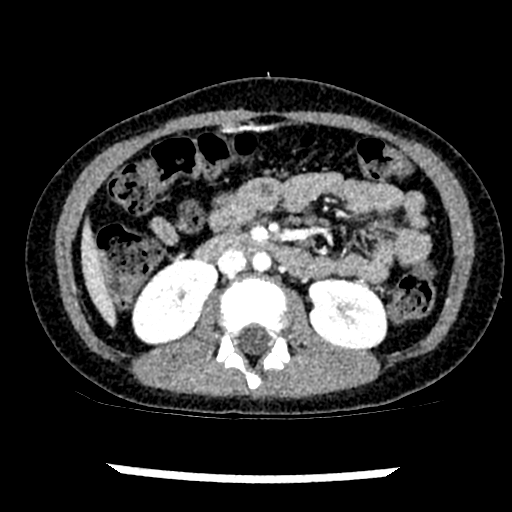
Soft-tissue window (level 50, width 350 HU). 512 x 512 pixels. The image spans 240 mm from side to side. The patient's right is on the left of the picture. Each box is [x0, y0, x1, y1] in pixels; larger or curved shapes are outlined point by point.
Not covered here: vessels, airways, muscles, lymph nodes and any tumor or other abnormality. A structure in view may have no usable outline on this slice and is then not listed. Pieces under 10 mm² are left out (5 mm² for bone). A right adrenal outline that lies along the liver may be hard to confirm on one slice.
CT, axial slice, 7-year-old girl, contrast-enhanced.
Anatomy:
| Structure | Location |
|---|---|
| Liver | outline 86,221 89,222 103,283 113,306 115,316 114,328 110,327 98,312 84,283 80,254 82,228 |
| Large intestine | outline 113,221 121,223 130,230 152,235 165,250 162,258 138,291 131,310 126,313 118,310 108,291 95,245 97,230; outline 206,130 227,137 237,132 253,132 258,137 257,149 247,162 241,164 234,161 225,173 212,181 204,177 189,179 179,176 166,193 140,215 129,214 120,203 108,197 106,181 124,164 147,159 154,142 170,136 194,137; [299, 132, 317, 147]; [355, 136, 415, 182]; [387, 260, 437, 327] |
| Right kidney | outline 187,260 204,262 217,271 216,283 203,303 199,317 190,330 180,337 162,343 143,340 137,335 133,324 133,312 140,294 161,270 |
| Small intestine | outline 334,171 342,173 345,178 390,183 404,193 409,189 419,190 425,198 424,212 430,223 427,229 432,239 429,254 407,268 400,267 396,258 388,277 380,283 370,283 354,275 332,274 314,279 310,275 298,277 288,272 275,257 284,246 300,247 333,259 353,251 369,257 378,240 392,235 404,221 403,207 391,215 348,212 342,200 331,193 323,193 299,212 287,211 279,205 270,213 262,213 252,225 244,225 240,231 213,233 206,223 199,235 189,237 183,234 176,246 166,245 149,228 150,220 158,215 173,221 176,205 181,200 193,198 208,207 217,191 233,188 251,178 265,175 283,182 303,172 |
| Duodenum | outline 242,233 248,233 256,241 271,242 279,247 279,251 272,255 266,250 246,252 239,248 232,247 222,251 214,263 203,261 194,257 194,252 203,243 214,236 219,234 |
| Spinal canal | [242, 331, 266, 354] |
| Left kidney | outline 323,280 351,282 377,296 386,313 385,335 377,345 364,349 335,345 326,341 314,329 310,321 314,303 309,290 314,283 |
| Bones | outline 250,278 263,280 278,287 284,296 285,308 280,316 281,326 274,333 257,322 250,322 230,335 233,348 243,362 244,368 242,370 227,367 218,359 222,339 227,333 223,322 221,302 223,295 230,287; [246, 372, 259, 387]; [264, 338, 289, 368] |
| Skin surface | outline 253,76 283,76 324,82 392,108 447,141 483,183 495,208 503,239 505,270 501,291 493,315 477,343 453,369 434,383 385,405 322,415 186,413 139,405 108,393 72,367 46,334 30,296 25,252 32,214 58,169 86,142 122,120 194,90 |